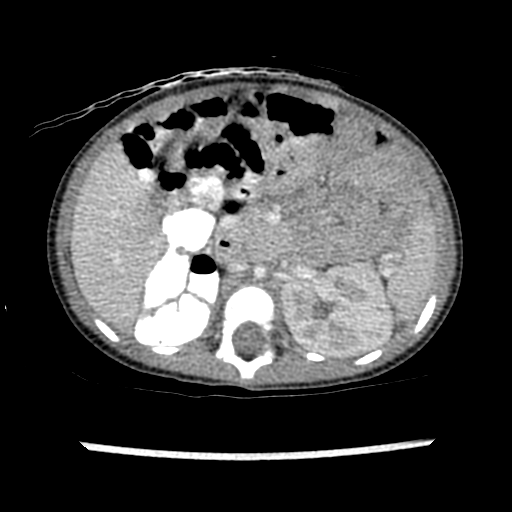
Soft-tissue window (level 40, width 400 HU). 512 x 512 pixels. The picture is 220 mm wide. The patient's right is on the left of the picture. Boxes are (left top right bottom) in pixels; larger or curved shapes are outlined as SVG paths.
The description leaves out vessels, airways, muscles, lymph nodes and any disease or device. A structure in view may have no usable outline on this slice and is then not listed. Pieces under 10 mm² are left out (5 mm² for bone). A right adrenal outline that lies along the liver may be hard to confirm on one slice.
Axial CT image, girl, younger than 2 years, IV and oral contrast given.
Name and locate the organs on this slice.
[{"structure": "spinal canal", "location": ["(233 323 263 356)"]},
{"structure": "liver", "location": ["outline M110 144L119 149L125 164L140 184L165 237L163 258L144 283L133 324L128 329L113 325L86 298L76 276L72 255V224L78 196L91 166L104 147Z"], "area": "21.1 cm²"},
{"structure": "spleen", "location": ["outline M427 203L431 207L436 222V244L429 287L417 312L408 321L398 323L392 313L387 284L402 262L419 216Z"], "area": "6.2 cm²"},
{"structure": "duodenum", "location": ["(213 235 239 265)"], "area": "1.2 cm²"},
{"structure": "small intestine", "location": ["outline M250 88L279 89L312 97L381 126L411 160L426 193L424 205L403 245L367 259L321 268H274L233 261L219 272L215 302L202 333L174 344H142L133 336L141 289L146 277L162 258L166 237L120 152L117 138L132 123L145 116L208 95Z with a hole M218 234L227 235L240 245L239 254L224 266H218L212 257V243Z"], "area": "88.5 cm²"},
{"structure": "large intestine", "location": ["(379 251 402 275)"]},
{"structure": "left kidney", "location": ["outline M357 262H369L381 278L390 309V335L377 348L357 356L327 357L305 349L288 330L282 308V288L315 272Z"], "area": "15.5 cm²"},
{"structure": "bones", "location": ["(96 320 118 340)", "(153 345 176 354)", "outline M251 286L263 290L271 298L273 307L272 314L267 321L269 327L267 329L263 324L249 319L240 323L231 334L233 352L245 362H250L269 352L271 354V361L261 365L251 377L243 378L240 371L232 363L224 361L222 358L217 357L216 354L223 340L222 331L226 319L225 309L228 300L235 292L244 287Z", "(307 353 323 361)", "(356 350 381 364)", "(415 296 436 331)"]},
{"structure": "skin surface", "location": ["outline M263 75L297 77L322 85L342 86L381 108L404 124L427 147L451 189L463 242L461 279L453 304L422 348L404 363L371 379L317 389L250 391L194 385L149 375L115 361L95 347L74 326L52 283L46 255V232L54 195L72 159L120 105L175 82Z"]}]